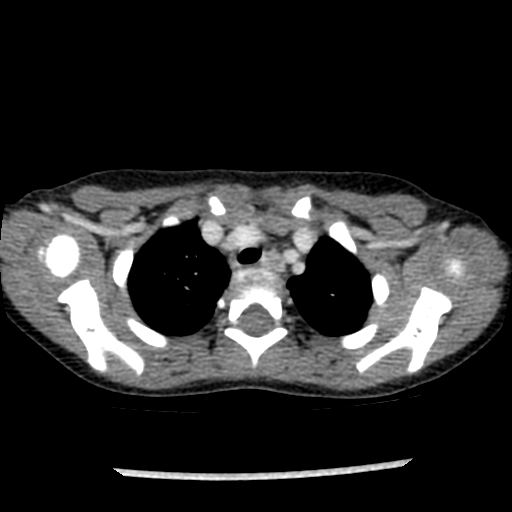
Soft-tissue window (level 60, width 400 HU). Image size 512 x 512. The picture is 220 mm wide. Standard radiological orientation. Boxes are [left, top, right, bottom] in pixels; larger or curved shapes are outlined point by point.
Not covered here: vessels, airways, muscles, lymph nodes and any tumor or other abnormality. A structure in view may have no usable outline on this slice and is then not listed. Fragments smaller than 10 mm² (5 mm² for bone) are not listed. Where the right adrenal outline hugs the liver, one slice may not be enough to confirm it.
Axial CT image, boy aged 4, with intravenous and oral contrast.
Anatomy:
- Spinal canal: outline 252,304 258,304 264,307 272,317 272,328 269,332 264,335 249,335 242,328 242,312
- Right lung: outline 189,221 195,223 201,239 223,257 229,278 211,316 201,327 191,333 167,334 148,324 134,307 129,276 137,254 152,237
- Left lung: outline 322,238 329,238 350,254 366,272 369,280 371,301 361,323 348,333 330,335 311,325 300,312 288,287 291,278 300,276 306,270 308,256
- Esophagus: [260, 249, 284, 274]
- Bones: outline 58,235 66,235 71,237 75,241 79,252 77,264 68,274 63,277 52,273 45,261 46,249 53,238; outline 85,279 89,281 96,294 99,316 105,327 118,341 132,349 141,358 143,369 139,374 118,355 108,350 103,353 106,365 104,370 95,368 88,361 88,351 71,324 70,307 67,303 58,300 64,290; [113, 249, 132, 287]; [127, 319, 165, 347]; [164, 216, 177, 224]; [209, 196, 225, 215]; [219, 300, 224, 306]; outline 278,327 283,328 286,331 285,335 265,349 257,358 255,364 252,362 252,358 247,350 242,345 225,334 226,329 235,328 248,336 261,337; outline 253,286 267,287 271,289 275,293 274,294 280,299 281,315 278,319 273,317 268,310 258,302 250,303 244,308 235,322 229,319 230,303 232,300 238,299 242,294 243,290 246,290; [292, 197, 310, 218]; [329, 222, 355, 252]; [343, 324, 377, 348]; outline 423,287 444,295 450,301 451,307 440,316 436,337 421,366 414,371 408,370 412,350 403,346 383,355 361,372 356,366 357,363 374,350 388,343 405,328; [372, 275, 389, 305]; [450, 261, 459, 274]
- Skin surface: outline 126,168 353,170 404,179 472,212 510,240 510,303 495,334 475,354 437,379 392,395 339,400 235,390 151,398 102,389 75,375 36,344 13,322 2,305 1,212 35,190 99,171